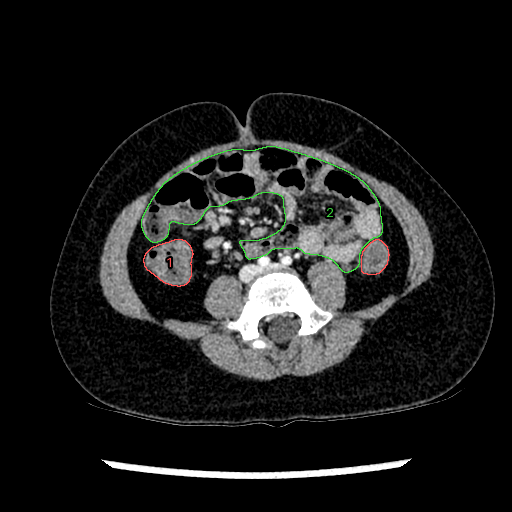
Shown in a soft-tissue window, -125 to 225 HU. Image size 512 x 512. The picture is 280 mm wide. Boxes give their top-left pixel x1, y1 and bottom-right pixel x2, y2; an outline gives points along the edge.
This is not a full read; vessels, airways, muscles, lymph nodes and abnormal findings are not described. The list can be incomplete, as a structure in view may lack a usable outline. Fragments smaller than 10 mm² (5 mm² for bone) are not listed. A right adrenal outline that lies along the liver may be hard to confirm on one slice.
Axial CT, male, 4 years old, contrast-enhanced.
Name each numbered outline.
1: large bowel
2: small bowel
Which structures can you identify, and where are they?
Small bowel: outline [266, 146, 285, 148, 342, 168, 362, 180, 374, 194, 380, 206, 382, 232, 361, 249, 355, 269, 344, 272, 331, 259, 304, 253, 296, 247, 275, 248, 265, 255, 248, 259, 240, 240, 265, 238, 284, 224, 283, 199, 272, 192, 210, 206, 194, 224, 172, 221, 167, 236, 160, 241, 152, 242, 145, 236, 141, 227, 142, 216, 158, 189, 174, 174, 226, 150, 254, 150]
Large bowel: outline [174, 239, 185, 240, 190, 245, 193, 253, 190, 263, 191, 276, 186, 284, 180, 286, 163, 282, 147, 270, 143, 262, 145, 253, 151, 247]; outline [375, 239, 381, 240, 387, 246, 389, 254, 387, 264, 379, 273, 363, 273, 361, 271, 362, 251, 370, 242]
Bone: outline [278, 272, 290, 275, 295, 273, 303, 282, 303, 286, 314, 304, 324, 312, 329, 312, 331, 317, 315, 332, 301, 335, 298, 333, 301, 318, 295, 312, 284, 311, 264, 315, 257, 323, 259, 335, 256, 338, 245, 340, 238, 329, 230, 328, 228, 325, 240, 317, 255, 281]; x1=253 y1=340 x2=265 y2=347
Body surface (skin): outline [272, 93, 314, 96, 357, 112, 396, 140, 456, 202, 483, 246, 493, 280, 493, 317, 481, 354, 461, 382, 437, 399, 418, 407, 379, 415, 248, 425, 178, 425, 111, 409, 85, 391, 70, 373, 56, 345, 50, 317, 56, 266, 86, 189, 110, 154, 133, 132, 158, 116, 197, 102, 214, 102, 242, 111, 258, 98]